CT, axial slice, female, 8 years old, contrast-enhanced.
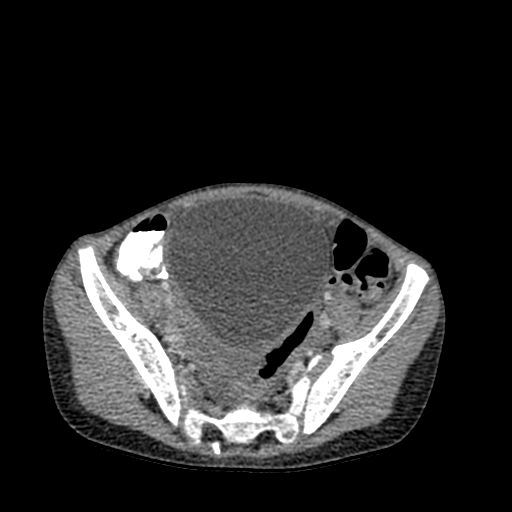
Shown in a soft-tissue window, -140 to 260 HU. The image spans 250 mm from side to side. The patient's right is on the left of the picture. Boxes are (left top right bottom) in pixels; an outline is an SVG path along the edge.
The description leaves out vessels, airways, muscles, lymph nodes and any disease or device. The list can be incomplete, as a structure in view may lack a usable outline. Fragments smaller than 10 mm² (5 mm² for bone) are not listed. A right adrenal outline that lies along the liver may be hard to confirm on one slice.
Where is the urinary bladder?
Outline M240 195L274 199L304 210L319 222L329 243V268L324 283L286 331L272 345L258 352L226 347L209 332L174 283L164 253L165 233L173 214L199 202Z.
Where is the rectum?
Outline M230 375L251 376L264 382L281 392V402L272 407L246 404L225 409L205 408L195 404L192 396V387L195 382L211 376Z.
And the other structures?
Small intestine: outline M168 208L173 211L168 218L161 245V256L166 278L142 281L124 279L113 268V254L119 240L141 219Z
Large intestine: outline M320 295L322 299L318 317L323 333V342L305 359L290 367L281 386L257 377L254 373V367L258 360L291 330Z; outline M341 216L359 224L393 260V281L390 287L373 301H365L345 292H331L326 287L333 270L331 229Z
Bones: outline M90 246L110 289L132 317L155 336L171 364L180 406L177 424L164 413L155 395L141 379L126 351L103 323L87 296L78 251Z; outline M409 264L420 267L428 277L415 305L312 432H304L306 398L299 413L292 414L298 430L288 442L281 441L274 429L267 428L246 441H237L231 436L226 437L221 429L205 419L199 425L197 443L187 433L186 416L192 409L217 420L242 409L263 418L289 413L294 386L306 377L309 380L306 394L309 395L314 383L332 362V350L337 345L364 337L379 323L400 292Z; (214 444 219 451); (308 355 320 369)
Skin surface: outline M229 182L273 183L317 194L341 207L359 223L417 253L434 270L445 311L441 354L427 403L413 428L397 443L365 457L309 470L280 473L205 471L163 465L105 449L76 432L61 415L48 378L42 315L50 279L66 250L80 237L143 214L173 196Z